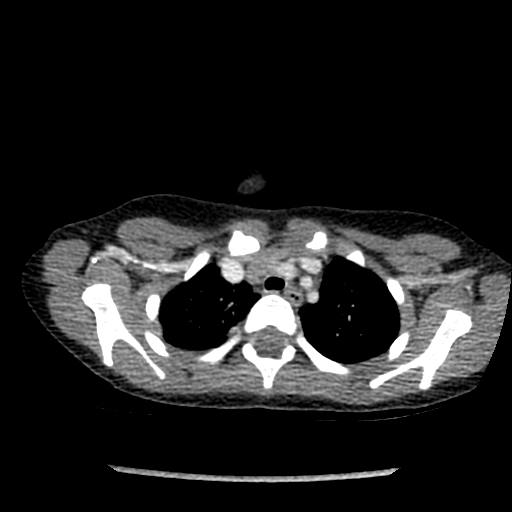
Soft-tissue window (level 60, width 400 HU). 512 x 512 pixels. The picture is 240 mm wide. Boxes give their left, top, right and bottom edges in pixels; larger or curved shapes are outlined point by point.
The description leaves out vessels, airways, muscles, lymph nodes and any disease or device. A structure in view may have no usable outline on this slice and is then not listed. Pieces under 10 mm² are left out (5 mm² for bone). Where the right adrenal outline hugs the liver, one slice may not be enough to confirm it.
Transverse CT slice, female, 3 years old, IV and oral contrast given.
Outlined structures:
- Spinal canal: left=252, top=326, right=286, bottom=355
- Right lung: outline (208, 265) (215, 266) (220, 276) (232, 286) (243, 282) (248, 284) (258, 297) (245, 315) (230, 326) (225, 339) (218, 345) (204, 349) (174, 345) (164, 337) (159, 316) (162, 302) (171, 291)
- Left lung: outline (335, 257) (375, 274) (387, 288) (398, 313) (397, 333) (389, 346) (359, 361) (343, 362) (326, 356) (307, 339) (302, 326) (300, 310) (320, 299) (324, 272)
- Esophagus: left=284, top=283, right=303, bottom=306
- Bones: outline (100, 283) (107, 284) (110, 287) (110, 295) (116, 306) (121, 322) (129, 334) (142, 347) (148, 358) (164, 373) (162, 378) (155, 372) (153, 367) (138, 350) (121, 338) (116, 339) (111, 347) (112, 364) (107, 365) (103, 361) (104, 358) (97, 334) (94, 311) (82, 299) (82, 294) (86, 288); left=145, top=295, right=159, bottom=319; left=146, top=332, right=167, bottom=356; left=184, top=252, right=209, bottom=279; outline (234, 338) (237, 338) (236, 341) (218, 360) (212, 362) (203, 358) (205, 355) (225, 345); left=229, top=231, right=259, bottom=255; outline (248, 343) (255, 350) (256, 355) (258, 357) (270, 358) (273, 360) (280, 360) (282, 358) (282, 353) (284, 349) (288, 346) (293, 347) (295, 350) (292, 357) (286, 361) (275, 373) (271, 386) (268, 388) (265, 387) (263, 384) (263, 376) (261, 372) (251, 361) (244, 356) (242, 348) (245, 344); left=244, top=294, right=296, bottom=334; outline (300, 335) (317, 352) (345, 368) (345, 371) (342, 373) (335, 373) (326, 372) (318, 368) (297, 342) (296, 340); left=306, top=232, right=326, bottom=250; left=347, top=250, right=364, bottom=264; outline (454, 309) (469, 316) (471, 326) (468, 331) (458, 336) (453, 341) (444, 360) (435, 370) (429, 386) (426, 388) (421, 388) (419, 386) (424, 371) (421, 365) (410, 367) (386, 379) (374, 388) (370, 386) (372, 380) (397, 369) (400, 365) (409, 363) (422, 354) (431, 343) (447, 311); left=387, top=279, right=404, bottom=302; left=389, top=333, right=408, bottom=358
- Skin surface: outline (251, 166) (265, 173) (267, 183) (263, 198) (271, 205) (394, 209) (427, 214) (452, 224) (510, 262) (510, 303) (489, 359) (469, 390) (426, 407) (357, 414) (215, 410) (166, 405) (141, 399) (112, 386) (67, 351) (38, 320) (25, 298) (22, 275) (30, 257) (56, 230) (152, 194) (224, 199) (234, 190) (240, 173)